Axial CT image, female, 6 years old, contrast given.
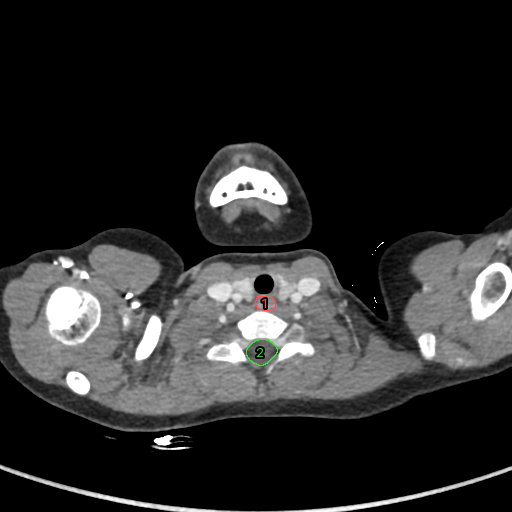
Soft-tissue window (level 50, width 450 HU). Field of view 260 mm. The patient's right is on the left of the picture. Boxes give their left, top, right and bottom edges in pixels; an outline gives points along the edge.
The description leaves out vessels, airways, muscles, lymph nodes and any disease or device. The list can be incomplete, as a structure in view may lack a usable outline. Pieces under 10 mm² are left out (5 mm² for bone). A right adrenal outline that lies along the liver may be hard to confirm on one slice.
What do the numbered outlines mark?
1: esophagus
2: vertebral canal
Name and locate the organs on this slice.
[{"structure": "vertebral canal", "location": ["outline (258, 339) (269, 340) (277, 348) (276, 354) (267, 363) (263, 365) (253, 363) (249, 360) (246, 355) (247, 347) (252, 342)"]},
{"structure": "esophagus", "location": ["left=255, top=295, right=275, bottom=310"]},
{"structure": "bone", "location": ["outline (63, 286) (87, 292) (99, 304) (99, 322) (81, 342) (64, 343) (55, 338) (49, 331) (48, 327) (50, 323) (46, 315) (46, 307) (54, 291)", "outline (71, 371) (79, 372) (87, 379) (89, 382) (89, 389) (86, 393) (78, 393) (68, 385) (66, 377) (68, 373)", "outline (152, 316) (157, 317) (161, 323) (158, 340) (149, 355) (143, 359) (138, 360) (135, 356) (136, 350) (142, 340) (148, 322)", "outline (233, 341) (238, 341) (237, 343) (242, 349) (245, 356) (245, 360) (233, 363) (224, 360) (211, 359) (207, 356) (209, 350) (212, 347) (221, 344) (229, 344)", "outline (242, 166) (265, 171) (271, 175) (284, 191) (286, 201) (282, 204) (275, 204) (252, 196) (248, 198) (236, 198) (227, 203) (213, 206) (210, 203) (210, 195) (216, 184) (223, 177)", "outline (258, 311) (263, 311) (272, 314) (286, 324) (281, 333) (275, 339) (270, 339) (267, 337) (256, 337) (253, 339) (247, 339) (243, 336) (241, 330) (238, 327) (238, 323) (254, 312)", "outline (293, 341) (300, 342) (303, 344) (309, 344) (312, 347) (313, 352) (311, 354) (303, 354) (298, 351) (289, 357) (278, 360) (279, 353) (283, 345)", "left=418, top=334, right=435, bottom=357", "outline (496, 262) (504, 264) (510, 270) (510, 291) (504, 302) (493, 313) (483, 319) (475, 319) (472, 314) (470, 297) (476, 286) (476, 279) (489, 265)"]},
{"structure": "body surface (skin)", "location": ["outline (239, 142) (262, 144) (288, 164) (309, 203) (310, 244) (329, 261) (352, 292) (371, 303) (378, 298) (380, 259) (394, 242) (417, 232) (473, 232) (510, 210) (510, 370) (429, 393) (364, 418) (242, 417) (214, 421) (170, 435) (153, 435) (113, 431) (68, 413) (32, 393) (1, 368) (1, 266) (45, 250) (73, 246) (115, 228) (149, 232) (187, 260) (202, 258) (209, 246) (196, 221) (196, 186) (210, 159) (225, 146)"]}]